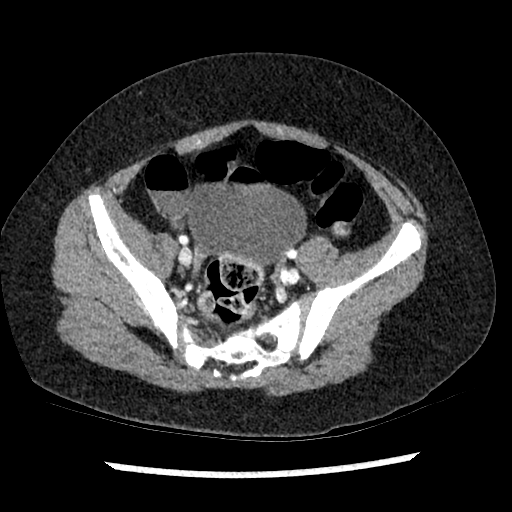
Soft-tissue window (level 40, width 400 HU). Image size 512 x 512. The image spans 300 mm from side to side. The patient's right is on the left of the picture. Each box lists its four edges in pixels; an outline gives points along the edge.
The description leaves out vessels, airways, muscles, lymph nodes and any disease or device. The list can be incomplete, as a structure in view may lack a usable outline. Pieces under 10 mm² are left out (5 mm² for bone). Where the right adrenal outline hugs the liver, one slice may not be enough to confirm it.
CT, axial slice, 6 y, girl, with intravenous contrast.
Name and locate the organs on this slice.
| Organ or tissue | Where |
|---|---|
| Large bowel | outline (161, 152) (169, 152) (179, 157) (191, 177) (192, 185) (186, 210) (187, 228) (182, 232) (172, 230) (158, 213) (144, 185) (143, 169) (147, 160) (152, 155); outline (260, 138) (294, 139) (328, 148) (343, 162) (346, 180) (358, 182) (365, 197) (349, 239) (326, 233) (314, 225) (313, 213) (321, 200) (308, 192) (304, 182) (276, 185) (266, 181) (207, 180) (194, 167) (193, 159) (198, 153) (225, 143) (237, 148) (240, 164) (250, 164); area 36.5 cm² |
| Bladder | outline (210, 182) (265, 184) (291, 195) (301, 203) (306, 213) (305, 237) (267, 265) (234, 255) (198, 250) (190, 230) (188, 207) (194, 188); area 27.1 cm² |
| Gonads | left=191, top=250, right=207, bottom=277; left=270, top=257, right=286, bottom=283; area 1.7 cm² |
| Rectum | outline (218, 256) (230, 256) (248, 261) (261, 266) (264, 270) (259, 298) (251, 317) (244, 324) (232, 329) (226, 329) (204, 318) (194, 302) (202, 291) (203, 275) (207, 264); area 13.1 cm² |
| Bone | outline (96, 194) (101, 198) (122, 243) (142, 266) (159, 279) (175, 306) (177, 314) (176, 347) (154, 324) (133, 286) (104, 251) (89, 204) (89, 196); outline (294, 302) (300, 308) (300, 327) (295, 346) (285, 361) (264, 367) (256, 376) (246, 377) (242, 375) (258, 364) (256, 359) (236, 363) (207, 355) (198, 368) (186, 361) (185, 350) (190, 342) (184, 340) (184, 328) (188, 331) (192, 343) (200, 348) (209, 349) (248, 330) (255, 332) with a hole (267, 333) (278, 339) (276, 348) (271, 352) (264, 350) (258, 343) (259, 338); left=214, top=370, right=219, bottom=376; left=231, top=375, right=236, bottom=380; outline (405, 223) (410, 223) (418, 232) (420, 246) (405, 259) (364, 282) (343, 298) (333, 313) (321, 339) (309, 355) (302, 359) (299, 353) (299, 344) (309, 309) (318, 292) (327, 287) (333, 288) (345, 285) (370, 270) (385, 255) |
| Body surface (skin) | outline (234, 52) (303, 54) (353, 68) (405, 101) (434, 131) (454, 161) (471, 198) (491, 257) (495, 306) (491, 325) (478, 349) (419, 402) (380, 419) (322, 435) (232, 437) (145, 425) (106, 415) (49, 392) (28, 371) (1, 298) (1, 224) (63, 141) (102, 103) (129, 85) (166, 68) (205, 56) |